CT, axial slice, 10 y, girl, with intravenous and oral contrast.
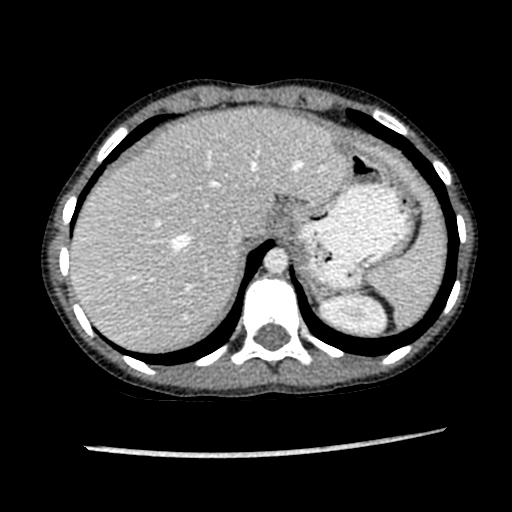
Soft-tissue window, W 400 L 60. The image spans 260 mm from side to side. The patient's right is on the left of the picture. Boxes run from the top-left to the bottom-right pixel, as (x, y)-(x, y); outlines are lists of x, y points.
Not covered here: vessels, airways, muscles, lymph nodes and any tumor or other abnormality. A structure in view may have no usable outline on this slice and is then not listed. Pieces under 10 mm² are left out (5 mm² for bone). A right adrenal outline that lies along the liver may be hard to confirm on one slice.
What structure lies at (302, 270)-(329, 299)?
Left adrenal.
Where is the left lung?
Outline (351, 110) (369, 116) (405, 138) (432, 166) (445, 188) (455, 216) (459, 240) (455, 278) (437, 317) (414, 340) (378, 355) (344, 351) (317, 337) (310, 330) (300, 310) (297, 286) (302, 290) (314, 315) (336, 332) (354, 338) (374, 340) (396, 336) (418, 324) (438, 295) (448, 262) (448, 227) (438, 196) (418, 168) (402, 149) (355, 121) (349, 115).
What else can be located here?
- Liver: outline (236, 107) (280, 110) (372, 144) (404, 164) (422, 182) (435, 203) (423, 207) (407, 181) (393, 167) (373, 154) (353, 150) (347, 157) (340, 188) (328, 198) (315, 202) (279, 194) (273, 198) (262, 233) (246, 239) (240, 246) (233, 286) (224, 308) (199, 337) (164, 352) (124, 347) (93, 324) (71, 280) (70, 252) (80, 211) (95, 187) (108, 174) (137, 155) (161, 131) (202, 114)
- Right lung: outline (154, 117) (159, 117) (159, 120) (149, 130) (123, 149) (114, 159) (110, 161) (107, 160) (109, 154) (132, 131) (147, 120); outline (240, 294) (241, 308) (237, 321) (229, 336) (216, 349) (196, 359) (182, 361) (180, 363) (150, 363) (139, 359) (136, 356) (139, 354) (169, 354) (171, 352) (184, 350) (201, 342) (224, 321); outline (267, 241) (271, 241) (272, 245) (264, 253) (255, 272) (244, 285) (243, 280) (246, 273) (246, 264) (248, 261) (248, 256) (251, 252)
- Vertebral canal: outline (270, 323) (281, 326) (287, 334) (287, 340) (283, 345) (277, 349) (269, 349) (261, 345) (257, 339) (258, 330) (263, 325)
- Esophagus: (267, 213)-(283, 235)
- Stomach: outline (354, 156) (370, 158) (387, 167) (408, 190) (416, 218) (404, 247) (391, 258) (372, 265) (365, 273) (360, 288) (337, 290) (323, 283) (307, 268) (288, 234) (278, 203) (289, 198) (305, 206) (314, 206) (331, 200) (345, 186)
- Left kidney: outline (342, 295) (364, 295) (378, 302) (387, 318) (385, 329) (378, 334) (364, 335) (344, 331) (330, 325) (318, 312) (318, 306) (328, 298)
- Spleen: outline (428, 209) (438, 211) (443, 229) (444, 260) (441, 278) (423, 314) (411, 325) (400, 329) (394, 322) (392, 306) (367, 282) (366, 276) (374, 266) (399, 257) (415, 241) (420, 231) (421, 215)
- Bone: (59, 248)-(68, 274); (62, 198)-(75, 222); (74, 305)-(91, 335); (98, 128)-(126, 160); (124, 356)-(153, 374); (197, 347)-(224, 365); outline (264, 278) (284, 282) (291, 287) (299, 318) (297, 337) (310, 358) (308, 363) (303, 363) (290, 355) (269, 360) (254, 356) (238, 364) (232, 360) (232, 357) (243, 348) (247, 336) (243, 319) (246, 293) (252, 284) with a hole (269, 321) (282, 325) (291, 336) (287, 344) (275, 351) (267, 350) (251, 339) (255, 331); (311, 338)-(341, 357); (374, 111)-(405, 133); (384, 346)-(409, 363); (434, 162)-(450, 183); (445, 282)-(459, 312); (458, 216)-(465, 241)
- Body surface (skin): outline (291, 78) (337, 82) (380, 98) (403, 114) (447, 160) (469, 202) (477, 230) (473, 272) (456, 319) (433, 349) (407, 370) (376, 383) (324, 395) (266, 394) (243, 399) (175, 397) (131, 385) (111, 375) (72, 338) (44, 285) (42, 241) (50, 212) (61, 190) (106, 126) (125, 108) (160, 88) (193, 79) (257, 84)